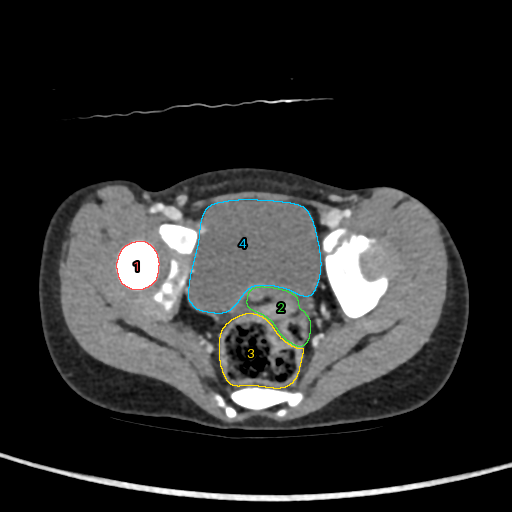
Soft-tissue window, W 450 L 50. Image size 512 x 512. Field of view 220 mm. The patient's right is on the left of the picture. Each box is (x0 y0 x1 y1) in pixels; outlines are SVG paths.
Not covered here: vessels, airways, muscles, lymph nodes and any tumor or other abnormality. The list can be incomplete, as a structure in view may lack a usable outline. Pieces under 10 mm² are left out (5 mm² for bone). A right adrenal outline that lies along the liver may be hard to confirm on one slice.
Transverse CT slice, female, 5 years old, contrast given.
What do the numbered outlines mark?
1: right proximal femur
2: large intestine
3: rectum
4: urinary bladder
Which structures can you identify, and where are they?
Large intestine: outline M260 286L286 290L297 297L299 307L310 320L309 338L304 345L297 346L286 340L269 319L247 306L248 292L252 288Z
Urinary bladder: outline M238 199L290 202L308 211L315 227L321 262L319 279L311 295H299L273 285H255L226 312L202 311L192 305L188 299V287L202 215L211 204Z
Rectum: outline M245 313L262 316L286 342L303 348L299 371L289 385L280 388L237 386L226 380L219 360L220 333L226 323Z
Right proximal femur: (116 241 159 289)
Other bones: (154 281 173 309); (159 224 196 253); (168 260 178 279); (231 388 302 409); (323 229 345 252); outline M353 235H362L369 240H373L369 243V247L358 257L362 276L369 282L382 277L387 279V287L377 303L369 311L356 318L348 316L342 309L328 278L325 262L329 254L334 253L344 241L348 242Z
Skin surface: outline M231 168L285 171L348 188H392L414 197L437 216L451 236L463 264L468 288V319L455 365L445 383L429 400L405 413L361 423L292 431H235L112 411L85 399L64 380L49 353L39 306V268L44 237L60 204L75 191L98 182L119 180L162 188L199 174Z